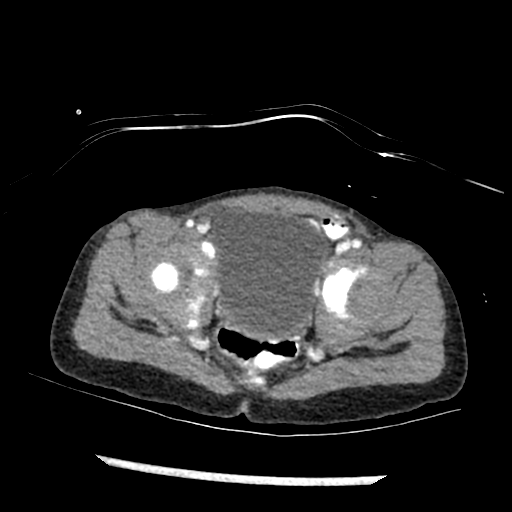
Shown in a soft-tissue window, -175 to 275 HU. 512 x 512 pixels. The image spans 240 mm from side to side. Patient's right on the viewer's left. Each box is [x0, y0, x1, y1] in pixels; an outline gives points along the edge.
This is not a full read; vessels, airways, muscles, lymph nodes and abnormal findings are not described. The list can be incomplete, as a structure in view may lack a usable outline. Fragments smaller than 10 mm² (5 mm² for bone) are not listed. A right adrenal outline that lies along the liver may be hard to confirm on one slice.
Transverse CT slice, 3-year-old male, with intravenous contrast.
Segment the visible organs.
The small bowel is at outline 303,216 337,216 346,219 350,223 351,228 346,236 335,241 330,241 325,237 321,230 314,223 305,219; area 1.7 cm². The bladder is at outline 234,208 273,210 301,218 314,225 327,243 328,258 317,280 309,321 293,336 255,337 229,325 218,312 211,220 216,211; area 27.3 cm². Rectum at outline 222,325 227,325 253,338 296,339 300,346 299,354 292,361 278,364 263,371 245,369 217,349 213,335 216,329; area 5.5 cm². Head of the right femur: outline 162,261 172,262 177,267 179,273 177,285 171,291 168,292 158,291 153,286 150,278 150,272 152,269; area 1.6 cm². Remaining bones at [188, 296, 202, 309]; outline 342,267 348,268 352,271 360,268 365,268 364,272 360,273 352,282 347,292 346,303 344,306 345,312 348,316 347,317 339,317 334,311 329,311 326,307 321,293 326,278 330,274 334,274. Body surface (skin): outline 264,186 310,192 339,202 413,242 434,260 454,294 466,343 465,377 452,396 413,411 369,421 311,427 265,425 242,419 207,417 142,401 78,381 57,366 50,346 54,315 80,252 100,228 133,210.